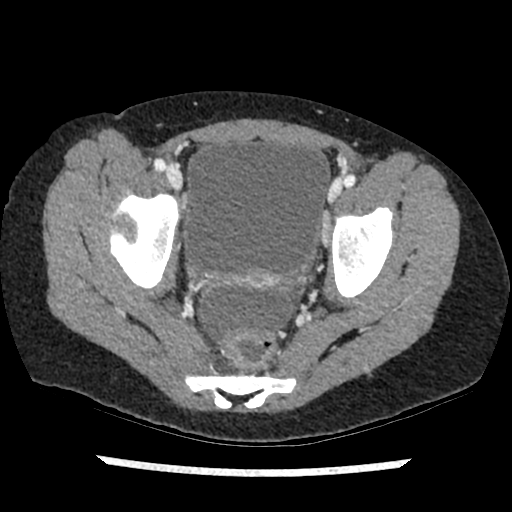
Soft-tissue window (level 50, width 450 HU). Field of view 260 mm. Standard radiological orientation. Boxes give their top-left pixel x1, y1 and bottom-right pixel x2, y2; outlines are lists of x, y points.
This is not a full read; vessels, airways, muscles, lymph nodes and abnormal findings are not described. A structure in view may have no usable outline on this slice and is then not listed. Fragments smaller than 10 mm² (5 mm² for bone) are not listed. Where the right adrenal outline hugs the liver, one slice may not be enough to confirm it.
Transverse CT slice, female, 10 years old, contrast-enhanced.
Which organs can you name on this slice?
Urinary bladder, rectum and uterus and cervix.
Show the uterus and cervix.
Outline [260, 273, 270, 274, 279, 278, 279, 281, 273, 285, 250, 286, 232, 280, 233, 277, 245, 277].
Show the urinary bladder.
Outline [234, 141, 300, 144, 319, 152, 326, 160, 328, 182, 317, 243, 307, 272, 299, 280, 285, 281, 268, 272, 203, 276, 186, 269, 184, 222, 189, 161, 202, 148].
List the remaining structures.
- Rectum: outline [246, 329, 267, 330, 274, 335, 277, 341, 278, 347, 276, 355, 265, 370, 251, 371, 240, 368, 230, 357, 222, 354, 222, 341, 230, 334]
- Bones: outline [159, 194, 169, 195, 175, 200, 178, 218, 170, 256, 162, 277, 154, 286, 145, 288, 131, 280, 111, 253, 110, 237, 113, 231, 121, 234, 130, 243, 136, 240, 136, 222, 125, 212, 116, 213, 124, 198, 134, 195, 148, 199]; outline [252, 375, 257, 378, 265, 376, 278, 379, 293, 378, 295, 380, 295, 385, 290, 392, 274, 392, 269, 394, 261, 405, 254, 408, 249, 408, 245, 404, 257, 394, 261, 393, 264, 390, 262, 388, 249, 393, 234, 394, 216, 387, 215, 391, 231, 403, 228, 408, 221, 408, 214, 402, 215, 396, 211, 389, 193, 391, 186, 383, 186, 377, 189, 376, 237, 377]; outline [378, 207, 386, 207, 392, 213, 390, 248, 379, 273, 370, 284, 352, 297, 343, 296, 338, 291, 333, 272, 331, 244, 336, 219, 347, 215, 363, 216]
- Skin surface: outline [208, 90, 285, 94, 340, 108, 417, 144, 460, 177, 487, 216, 510, 267, 510, 300, 489, 358, 470, 386, 443, 399, 356, 429, 258, 447, 208, 439, 149, 423, 75, 393, 44, 385, 31, 375, 1, 300, 1, 212, 20, 168, 42, 142, 68, 120, 92, 113, 118, 111, 174, 94]